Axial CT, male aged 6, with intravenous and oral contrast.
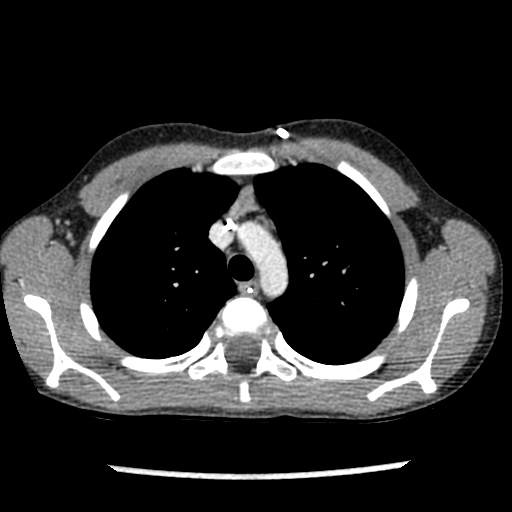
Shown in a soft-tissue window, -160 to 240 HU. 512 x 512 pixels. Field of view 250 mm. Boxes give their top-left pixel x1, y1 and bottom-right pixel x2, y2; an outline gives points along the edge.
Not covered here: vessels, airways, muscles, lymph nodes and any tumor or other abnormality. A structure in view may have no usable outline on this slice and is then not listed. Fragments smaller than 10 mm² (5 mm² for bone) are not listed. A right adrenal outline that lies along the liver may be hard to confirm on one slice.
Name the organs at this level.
Right lung, spinal canal, esophagus and left lung.
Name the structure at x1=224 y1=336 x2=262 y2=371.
Spinal canal.
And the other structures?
Right lung: outline [173, 170, 212, 174, 235, 185, 235, 197, 207, 230, 207, 239, 223, 255, 224, 268, 235, 291, 223, 302, 192, 347, 167, 357, 143, 357, 125, 349, 102, 326, 92, 300, 92, 265, 112, 223, 136, 193, 155, 178]
Esophagus: x1=239 y1=280 x2=258 y2=298
Left lung: outline [303, 164, 324, 166, 357, 185, 389, 223, 401, 254, 403, 289, 393, 324, 372, 349, 346, 363, 323, 363, 297, 351, 286, 340, 268, 308, 288, 289, 290, 271, 278, 228, 256, 193, 254, 184, 263, 174]
Bones: outline [27, 294, 39, 296, 43, 298, 49, 305, 56, 339, 62, 351, 72, 361, 102, 378, 119, 395, 117, 400, 112, 399, 98, 381, 72, 367, 66, 368, 58, 376, 58, 384, 55, 387, 48, 385, 46, 380, 54, 366, 54, 353, 51, 345, 50, 334, 46, 326, 46, 322, 42, 316, 35, 310, 28, 307, 23, 300]; x1=81 y1=304 x2=99 y2=339; outline [122, 196, 126, 197, 124, 204, 112, 219, 98, 242, 93, 247, 90, 246, 91, 237, 98, 222, 110, 206, 118, 198]; outline [205, 334, 207, 334, 210, 340, 209, 347, 203, 355, 181, 370, 171, 370, 159, 373, 145, 372, 133, 369, 124, 364, 124, 360, 128, 357, 162, 360, 180, 356, 196, 347]; outline [218, 344, 220, 344, 222, 347, 223, 356, 227, 364, 225, 371, 222, 372, 217, 369, 214, 369, 204, 375, 201, 379, 192, 378, 188, 372, 190, 367, 211, 354]; x1=214 y1=152 x2=274 y2=173; x1=222 y1=298 x2=265 y2=332; x1=240 y1=383 x2=250 y2=401; outline [264, 341, 267, 342, 271, 352, 276, 357, 295, 369, 295, 377, 289, 381, 286, 381, 272, 373, 268, 369, 264, 369, 260, 372, 256, 370, 257, 363, 261, 355, 262, 343]; outline [278, 332, 280, 332, 284, 341, 295, 352, 319, 364, 338, 366, 360, 362, 372, 357, 380, 357, 382, 359, 375, 369, 355, 379, 339, 380, 315, 378, 305, 375, 278, 351, 275, 345, 275, 339]; outline [341, 162, 344, 162, 353, 168, 371, 184, 385, 202, 388, 210, 387, 212, 385, 212, 358, 183, 338, 169, 338, 166]; outline [462, 298, 466, 299, 469, 302, 469, 305, 464, 311, 455, 313, 447, 321, 440, 336, 440, 340, 437, 343, 438, 344, 435, 353, 431, 359, 430, 377, 435, 384, 435, 389, 432, 392, 426, 393, 417, 380, 410, 380, 401, 385, 395, 386, 383, 392, 375, 399, 370, 400, 367, 395, 379, 386, 386, 382, 403, 378, 413, 373, 424, 363, 438, 337, 444, 309, 449, 302]; outline [412, 280, 416, 283, 417, 295, 415, 306, 408, 324, 401, 330, 399, 317, 400, 308, 407, 287]
Skin surface: outline [313, 118, 349, 120, 381, 133, 408, 157, 440, 194, 476, 219, 493, 238, 503, 273, 501, 317, 493, 344, 473, 375, 454, 393, 433, 405, 397, 419, 372, 423, 327, 423, 294, 418, 237, 422, 115, 415, 73, 409, 47, 398, 35, 384, 22, 359, 1, 303, 1, 231, 61, 189, 107, 142, 134, 128, 186, 122, 223, 130, 250, 131]